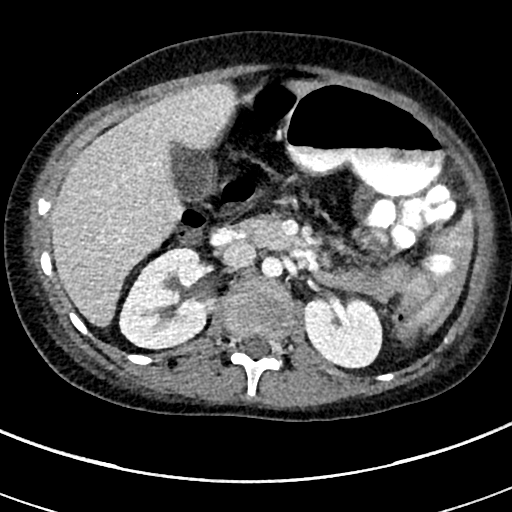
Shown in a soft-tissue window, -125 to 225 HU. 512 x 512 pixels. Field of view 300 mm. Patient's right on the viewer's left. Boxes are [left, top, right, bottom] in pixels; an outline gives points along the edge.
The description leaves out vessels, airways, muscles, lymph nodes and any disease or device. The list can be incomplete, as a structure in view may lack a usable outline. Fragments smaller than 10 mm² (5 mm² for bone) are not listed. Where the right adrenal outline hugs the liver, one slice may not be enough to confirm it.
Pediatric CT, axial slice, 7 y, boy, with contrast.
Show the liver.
Outline 217,83 229,84 237,95 227,129 219,143 208,149 174,136 165,140 165,180 180,206 175,227 170,235 131,267 111,321 107,326 97,328 74,306 54,264 51,221 62,183 80,153 126,118 177,92; [285, 78, 318, 92].
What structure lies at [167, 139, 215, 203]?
Gallbladder.
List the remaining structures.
- Right kidney: outline 184,246 199,254 199,273 189,287 181,284 177,275 170,275 165,280 168,287 179,293 179,298 164,307 160,317 163,321 171,320 182,300 192,297 203,304 206,324 195,336 173,347 138,347 128,341 118,327 124,301 147,263 168,250
- Large intestine: outline 246,174 257,176 263,180 263,192 255,200 235,213 210,222 205,229 201,245 181,244 154,251 175,232 184,208 203,202 227,180; [351, 183, 374, 221]; outline 401,305 409,306 413,310 411,315 404,322 405,329 410,333 418,334 413,344 409,346 405,346 400,342 393,331 390,321 390,317 393,310
- Duodenum: [209, 224, 251, 248]; outline 304,246 312,246 317,249 319,253 319,268 314,273 309,272 298,259 289,255 288,253 302,248
- Spinal canal: [240, 334, 269, 358]
- Pancreas: [245, 216, 305, 250]
- Small intestine: [247, 81, 297, 125]; outline 439,182 447,186 456,202 447,227 460,218 466,207 473,211 473,246 464,277 451,273 416,309 407,303 399,303 401,294 398,292 388,302 382,303 358,291 322,285 313,279 321,267 326,238 336,233 349,235 352,228 365,218 378,196 392,200 413,198
- Stomach: outline 329,82 372,92 421,118 435,132 446,151 445,163 436,179 416,194 391,197 375,191 347,166 323,176 303,175 295,167 286,148 286,122 303,93
- Left kidney: outline 354,297 370,305 382,329 379,352 370,364 363,367 345,367 326,359 310,341 305,326 305,306 315,299 327,302 337,322 341,326 347,326 350,322 345,306
- Spleen: outline 452,276 454,276 458,281 451,295 444,305 424,327 416,331 409,330 406,327 406,322
- Bones: [38, 199, 50, 214]; [40, 252, 51, 274]; [70, 313, 86, 333]; [128, 355, 151, 364]; outline 236,352 245,354 254,362 262,358 274,358 280,362 279,367 277,369 266,368 261,372 257,379 255,385 255,392 253,395 250,395 248,393 248,375 245,367 242,364 234,363 231,360 231,356; [379, 374, 392, 379]
- Skin surface: outline 241,30 333,36 367,44 402,59 427,76 453,101 493,160 510,197 510,306 484,358 463,380 443,393 384,413 338,421 275,421 231,415 152,413 111,403 70,384 48,365 24,330 1,261 1,219 18,172 35,143 80,97 138,58 185,40